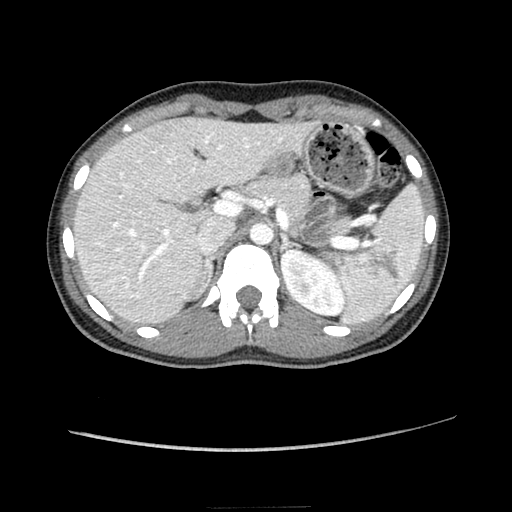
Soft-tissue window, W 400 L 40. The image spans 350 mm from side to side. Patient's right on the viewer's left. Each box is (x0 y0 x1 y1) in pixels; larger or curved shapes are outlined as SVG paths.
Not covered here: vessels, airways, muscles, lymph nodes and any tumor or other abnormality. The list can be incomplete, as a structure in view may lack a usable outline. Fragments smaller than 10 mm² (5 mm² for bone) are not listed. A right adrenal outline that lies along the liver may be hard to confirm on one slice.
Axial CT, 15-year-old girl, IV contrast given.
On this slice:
| Organ or tissue | Where |
|---|---|
| Liver | outline M178 118L246 124L320 122L303 140L300 156L294 151L274 153L247 181L210 187L201 197L155 198L158 205L181 214L194 215L204 210L212 214L195 230L202 265L190 297L167 319L142 322L118 314L91 291L80 268L74 244L75 214L84 184L104 153L153 124Z |
| Gallbladder | (156 198 201 213) |
| Right adrenal gland | outline M209 255L214 256L212 261V273L210 279L200 296L197 299L192 300V296L202 279L204 261L206 257Z |
| Spinal canal | (237 286 259 305) |
| Pancreas | outline M295 173L303 174L308 179L310 189L309 196L294 222L278 205L275 199L257 197L245 191L246 185L251 181L264 177H288Z; (331 216 350 235) |
| Stomach | (264 153 293 175); outline M324 122L348 125L364 140L371 152L373 177L368 187L357 197H346L333 191L314 179L308 171L304 155L305 143L310 134Z |
| Left adrenal gland | (279 232 301 253) |
| Left kidney | outline M290 249L305 252L320 259L335 272L344 298L343 307L338 314L328 316L310 311L291 295L281 269L282 255Z |
| Small intestine | outline M317 190L330 194L338 203L343 204L346 207V212L331 224L327 243L322 246L313 247L304 243L299 238L293 237L290 234V228L298 220L311 194Z |
| Spleen | outline M412 183L419 192L423 212L422 242L413 273L382 311L362 321H341L346 303L342 281L336 270L318 254L323 251L358 253L369 249L374 242V226L389 204Z |
| Large intestine | outline M368 130H375L383 134L399 150L401 155L400 174L395 183L386 189H382L378 185L376 158L374 152L364 137V132Z |
| Bones | (62 228 74 257); outline M84 165H86L89 168L88 175L83 184L79 188L75 189L73 185L75 176L80 168Z; outline M88 295L93 296L106 309L111 317L110 319H105L91 307L87 299Z; (124 125 131 131); (137 326 158 338); outline M242 244L261 248L270 257L271 265L279 281L275 298L278 306V322L275 327L270 325L268 317H261L256 322L252 321L254 314L261 317L263 311L258 305L261 292L250 284L242 286L236 292L239 306L235 316L230 319L231 324L228 327L222 323L220 317L221 299L219 297L211 303L203 305L210 289L217 285L226 256L232 249Z; (240 314 252 332); (323 325 349 336); outline M410 284L414 285L411 295L402 306L395 311L390 312L396 298Z; (406 155 422 177); (424 215 436 243) |
| Skin surface | outline M198 80L333 82L378 103L418 141L435 170L443 192L449 220V248L435 296L420 322L403 340L379 353L313 369L269 365L196 369L159 365L110 351L76 327L56 291L46 252L50 209L62 173L81 145L122 109L157 90Z |